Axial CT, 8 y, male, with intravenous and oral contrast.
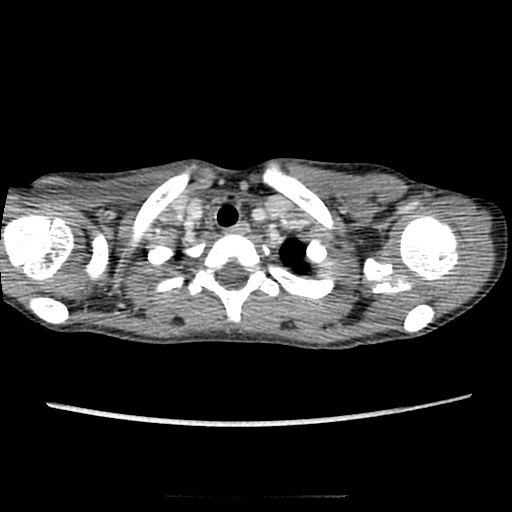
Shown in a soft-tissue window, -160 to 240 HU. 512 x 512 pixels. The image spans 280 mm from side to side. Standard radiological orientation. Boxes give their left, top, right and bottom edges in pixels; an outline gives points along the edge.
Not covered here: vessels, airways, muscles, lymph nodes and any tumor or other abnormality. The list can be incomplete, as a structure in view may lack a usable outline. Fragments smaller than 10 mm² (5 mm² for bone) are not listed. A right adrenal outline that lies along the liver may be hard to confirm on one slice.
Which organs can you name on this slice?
Spinal canal, esophagus and left lung.
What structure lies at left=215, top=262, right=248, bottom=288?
Spinal canal.
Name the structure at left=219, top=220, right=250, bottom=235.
Esophagus.
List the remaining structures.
- Left lung: left=280, top=240, right=305, bottom=267
- Bones: outline (30, 215) (38, 215) (43, 219) (48, 219) (51, 225) (55, 219) (59, 218) (69, 228) (73, 239) (73, 246) (67, 257) (50, 277) (43, 279) (30, 277) (24, 272) (23, 263) (13, 265) (5, 248) (3, 235) (6, 227) (12, 221); left=30, top=298, right=68, bottom=323; left=87, top=235, right=108, bottom=277; outline (182, 175) (186, 178) (186, 182) (182, 192) (173, 199) (149, 224) (144, 225) (139, 233) (136, 232) (134, 230) (136, 217) (147, 199) (168, 180); left=148, top=246, right=171, bottom=264; left=160, top=277, right=182, bottom=290; left=187, top=243, right=204, bottom=257; outline (208, 269) (213, 270) (210, 273) (214, 280) (228, 291) (241, 290) (246, 286) (252, 274) (257, 271) (261, 271) (266, 278) (277, 285) (278, 292) (274, 296) (271, 296) (260, 289) (261, 286) (259, 285) (256, 289) (252, 290) (244, 300) (241, 305) (239, 320) (234, 321) (230, 319) (224, 303) (213, 290) (201, 285) (201, 289) (198, 292) (193, 294) (190, 292) (188, 287) (193, 282) (196, 274) (200, 270) (206, 271); left=205, top=235, right=259, bottom=268; outline (271, 168) (281, 176) (296, 180) (316, 195) (329, 212) (332, 222) (331, 225) (327, 226) (323, 224) (265, 181) (264, 175); outline (270, 268) (279, 268) (290, 274) (308, 280) (329, 279) (331, 281) (331, 289) (326, 294) (315, 299) (293, 294) (288, 291) (270, 273); left=306, top=241, right=326, bottom=262; left=364, top=259, right=392, bottom=280; left=373, top=279, right=409, bottom=292; outline (426, 216) (438, 221) (442, 227) (447, 226) (456, 241) (454, 249) (457, 254) (457, 259) (455, 260) (457, 262) (446, 273) (440, 275) (438, 279) (427, 279) (419, 275) (403, 261) (400, 252) (400, 240) (403, 231) (413, 220); left=404, top=305, right=432, bottom=331
- Skin surface: outline (275, 158) (377, 164) (426, 184) (487, 200) (502, 212) (510, 226) (511, 249) (507, 262) (490, 290) (471, 308) (444, 325) (417, 337) (344, 349) (220, 341) (153, 344) (95, 333) (62, 332) (33, 321) (1, 296) (1, 210) (16, 187) (55, 172) (113, 172) (186, 159) (242, 168)